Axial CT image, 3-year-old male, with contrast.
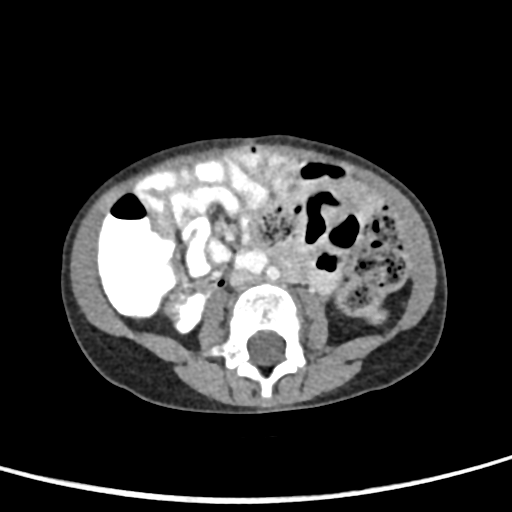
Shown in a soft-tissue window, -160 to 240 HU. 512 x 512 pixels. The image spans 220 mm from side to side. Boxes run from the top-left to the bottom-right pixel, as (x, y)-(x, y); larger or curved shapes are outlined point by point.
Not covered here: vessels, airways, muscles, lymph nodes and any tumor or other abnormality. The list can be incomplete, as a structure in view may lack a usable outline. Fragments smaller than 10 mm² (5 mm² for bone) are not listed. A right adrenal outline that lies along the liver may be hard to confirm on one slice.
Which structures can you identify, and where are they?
| Label | Position |
|---|---|
| Large bowel | outline (126, 191) (132, 191) (145, 203) (152, 225) (177, 244) (171, 262) (184, 292) (199, 290) (223, 277) (227, 279) (226, 286) (208, 298) (199, 322) (187, 333) (176, 330) (161, 305) (148, 316) (126, 315) (119, 312) (104, 293) (97, 269) (100, 231) (110, 205); (253, 197)-(303, 247); outline (384, 198) (392, 204) (401, 225) (408, 257) (407, 277) (401, 288) (387, 294) (373, 309) (360, 316) (351, 316) (334, 304) (334, 298) (347, 282) (347, 269) (364, 224) |
| Small bowel | outline (244, 144) (340, 164) (381, 192) (382, 197) (361, 226) (345, 268) (345, 280) (333, 295) (323, 296) (312, 285) (283, 280) (273, 263) (269, 263) (260, 275) (253, 275) (242, 269) (232, 270) (232, 261) (228, 260) (201, 278) (192, 280) (184, 267) (179, 243) (154, 225) (150, 207) (133, 189) (146, 176) with a hole (278, 195) (300, 198) (304, 202) (304, 213) (295, 232) (282, 245) (267, 249) (252, 239) (253, 215) (261, 204) |
| Left kidney | (366, 308)-(387, 324) |
| Bone | outline (262, 284) (281, 288) (290, 296) (295, 306) (298, 343) (304, 359) (302, 366) (294, 372) (283, 374) (271, 385) (271, 394) (268, 397) (262, 395) (259, 380) (239, 375) (236, 366) (229, 368) (224, 355) (209, 353) (230, 335) (230, 322) (240, 296) (248, 289) with a hole (258, 329) (272, 329) (286, 340) (287, 359) (279, 364) (267, 379) (262, 378) (247, 362) (246, 342) |
| Body surface (skin) | outline (270, 134) (314, 140) (365, 158) (394, 176) (420, 201) (435, 228) (446, 274) (445, 318) (434, 350) (417, 369) (386, 387) (327, 405) (289, 411) (257, 414) (185, 411) (152, 403) (115, 385) (83, 353) (71, 330) (62, 300) (63, 247) (77, 212) (109, 177) (150, 153) (201, 139) |